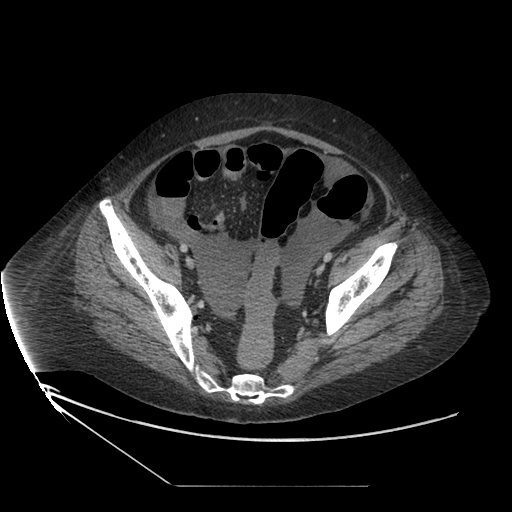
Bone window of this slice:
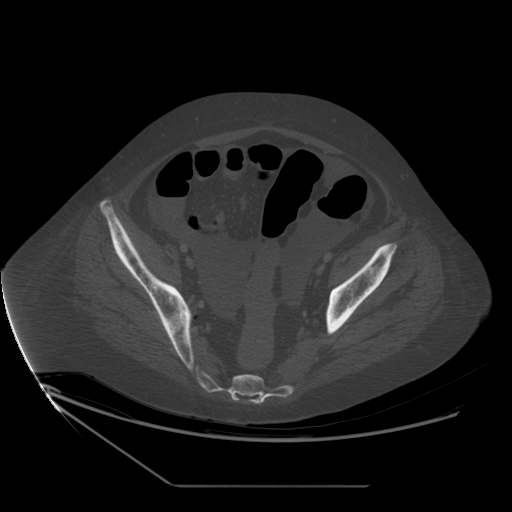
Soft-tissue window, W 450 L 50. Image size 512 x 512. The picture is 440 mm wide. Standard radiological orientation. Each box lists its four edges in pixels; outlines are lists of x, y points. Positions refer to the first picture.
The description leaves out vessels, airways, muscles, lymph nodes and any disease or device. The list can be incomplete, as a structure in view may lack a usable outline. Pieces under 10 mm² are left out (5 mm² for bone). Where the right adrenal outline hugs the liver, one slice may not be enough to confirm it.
Transverse CT slice, 16-year-old boy, IV and oral contrast given.
On this slice:
Small intestine: left=183, top=210, right=223, bottom=231; outline (259, 142) (271, 142) (283, 150) (278, 167) (270, 177) (260, 179) (247, 167) (237, 179) (227, 179) (220, 171) (206, 180) (199, 180) (197, 178) (195, 168) (196, 151) (214, 149) (221, 152) (229, 146) (235, 146) (243, 150)
Large intestine: left=153, top=149, right=194, bottom=216; outline (299, 146) (308, 146) (317, 153) (323, 161) (324, 173) (308, 202) (299, 210) (297, 220) (277, 240) (280, 257) (273, 274) (275, 314) (269, 320) (258, 319) (246, 312) (245, 294) (258, 248) (261, 205) (285, 156); left=315, top=172, right=368, bottom=221
Rectum: left=236, top=320, right=273, bottom=369
Bones: outline (106, 199) (150, 271) (162, 281) (173, 285) (185, 300) (191, 312) (190, 335) (194, 365) (222, 388) (221, 391) (205, 390) (192, 377) (193, 372) (171, 349) (172, 345) (162, 329) (156, 309) (148, 295) (131, 277) (114, 252) (108, 225) (99, 205); outline (240, 374) (252, 374) (260, 377) (263, 381) (263, 386) (270, 390) (277, 388) (279, 386) (290, 385) (293, 388) (293, 391) (285, 397) (278, 395) (269, 396) (261, 403) (251, 402) (249, 400) (251, 397) (248, 395) (239, 394) (238, 399) (234, 400) (231, 398) (227, 389) (232, 385) (232, 379); outline (391, 242) (396, 244) (396, 248) (387, 273) (381, 283) (334, 334) (329, 334) (326, 328) (326, 308) (330, 291) (364, 263) (379, 245)
Skin surface: outline (235, 92) (318, 98) (353, 113) (379, 132) (404, 159) (479, 259) (490, 291) (489, 308) (484, 318) (450, 358) (428, 373) (345, 409) (281, 425) (238, 427) (175, 415) (131, 399) (83, 373) (54, 371) (41, 376) (34, 373) (18, 346) (2, 301) (1, 268) (146, 127) (193, 100)